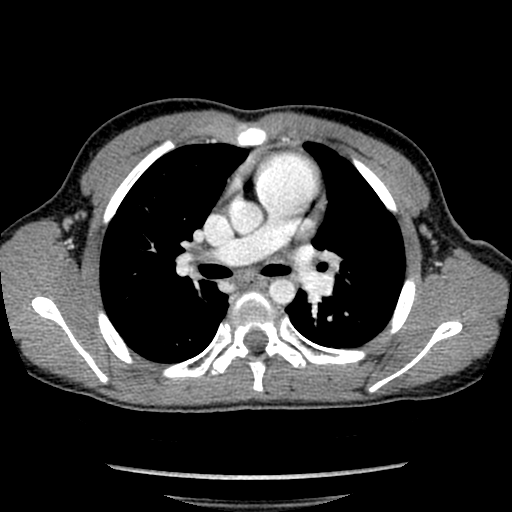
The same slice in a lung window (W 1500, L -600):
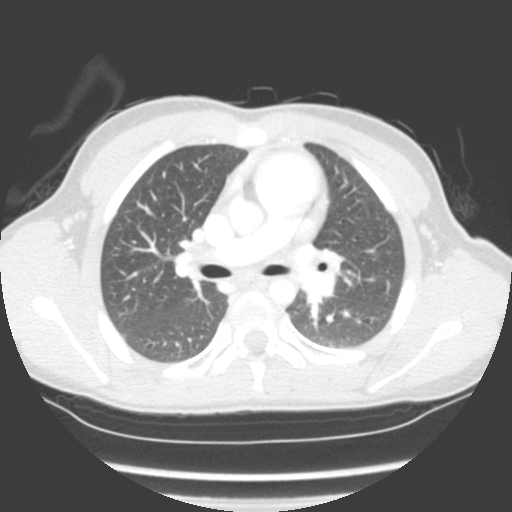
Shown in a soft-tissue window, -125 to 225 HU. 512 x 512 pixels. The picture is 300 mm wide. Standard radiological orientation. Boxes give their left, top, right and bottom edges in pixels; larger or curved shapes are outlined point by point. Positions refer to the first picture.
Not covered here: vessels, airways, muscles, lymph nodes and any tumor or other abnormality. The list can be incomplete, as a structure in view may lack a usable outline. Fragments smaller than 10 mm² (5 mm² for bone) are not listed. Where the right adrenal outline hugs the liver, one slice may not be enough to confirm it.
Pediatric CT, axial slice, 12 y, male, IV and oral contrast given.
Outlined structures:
Right lung: outline (204, 144) (227, 144) (244, 150) (246, 155) (225, 178) (223, 188) (201, 225) (191, 232) (189, 238) (178, 242) (179, 252) (169, 258) (173, 261) (176, 275) (188, 278) (201, 300) (208, 302) (202, 295) (200, 282) (213, 282) (217, 290) (227, 297) (227, 307) (212, 338) (198, 353) (179, 361) (157, 361) (133, 349) (106, 310) (100, 284) (102, 246) (110, 223) (140, 177) (163, 156) (184, 146) with a hole (142, 232) (154, 242) (157, 254) (144, 251) (149, 243); about 65.5 cm² on this slice
Thymus: outline (276, 143) (283, 143) (288, 145) (283, 148) (273, 148) (267, 150) (245, 179) (238, 178) (234, 175) (237, 169) (246, 161) (248, 155) (253, 150); about 2.0 cm² on this slice
Esophagus: outline (242, 276) (259, 277) (266, 280) (268, 284) (264, 288) (245, 288) (238, 285) (238, 281); about 1.1 cm² on this slice
Spinal canal: outline (252, 330) (261, 330) (267, 338) (265, 347) (261, 351) (252, 351) (244, 343) (245, 335)
Left lung: outline (310, 142) (332, 150) (357, 171) (393, 217) (401, 235) (405, 265) (395, 305) (384, 326) (357, 345) (326, 345) (313, 341) (294, 326) (287, 311) (301, 291) (315, 326) (320, 305) (334, 294) (345, 259) (313, 243) (326, 217) (330, 200) (324, 172) (305, 146); about 43.4 cm² on this slice
Skeleton: outline (36, 297) (45, 297) (53, 302) (75, 340) (90, 356) (98, 369) (107, 378) (104, 382) (98, 377) (83, 356) (74, 347) (64, 329) (57, 322) (52, 319) (43, 317) (33, 308) (31, 303) (32, 300); outline (100, 314) (103, 314) (106, 317) (120, 337) (131, 360) (129, 362) (126, 362) (119, 358) (111, 350) (104, 339) (100, 330) (98, 320); outline (167, 142) (170, 142) (173, 146) (157, 157) (139, 175) (120, 201) (114, 213) (106, 221) (104, 219) (106, 208) (112, 196) (122, 182) (143, 159); outline (220, 326) (229, 326) (230, 341) (217, 353) (202, 374) (195, 377) (170, 377) (165, 375) (164, 372) (168, 368) (189, 360) (205, 350) (214, 340); outline (250, 322) (259, 322) (261, 324) (271, 322) (276, 329) (278, 339) (288, 347) (298, 352) (304, 360) (305, 364) (303, 366) (300, 363) (297, 366) (294, 366) (277, 352) (270, 355) (265, 349) (269, 341) (266, 332) (258, 325) (253, 323) (243, 335) (242, 339) (242, 342) (248, 351) (247, 353) (243, 357) (238, 355) (233, 357) (222, 372) (218, 371) (212, 373) (214, 369) (214, 362) (222, 356) (234, 342) (234, 334) (238, 327) (244, 326); left=236, top=292, right=269, bottom=309; outline (249, 128) (259, 129) (264, 132) (265, 136) (258, 144) (239, 143) (239, 135); left=250, top=362, right=264, bottom=390; outline (285, 318) (298, 333) (314, 344) (338, 350) (359, 351) (363, 353) (363, 356) (356, 361) (343, 364) (314, 363) (310, 361) (300, 349) (291, 342) (284, 339) (280, 334) (280, 326); outline (355, 160) (363, 164) (385, 186) (392, 197) (395, 204) (395, 209) (389, 208) (383, 202) (357, 168) (354, 162); outline (448, 321) (459, 322) (462, 326) (461, 329) (456, 334) (442, 338) (435, 342) (412, 366) (399, 375) (382, 384) (373, 391) (370, 391) (370, 388) (373, 385) (396, 373) (414, 359) (427, 345) (438, 327); outline (407, 281) (410, 281) (414, 284) (414, 298) (412, 305) (405, 321) (396, 331) (392, 332) (392, 321) (396, 306) (402, 288)
Outer skin contour: outline (171, 97) (204, 98) (246, 109) (288, 104) (342, 108) (375, 118) (414, 142) (431, 163) (447, 205) (459, 225) (470, 235) (510, 256) (510, 299) (497, 339) (479, 377) (460, 391) (431, 400) (335, 409) (245, 409) (213, 413) (125, 409) (59, 389) (36, 378) (22, 359) (1, 300) (1, 231) (57, 190) (85, 141) (103, 123) (134, 106)